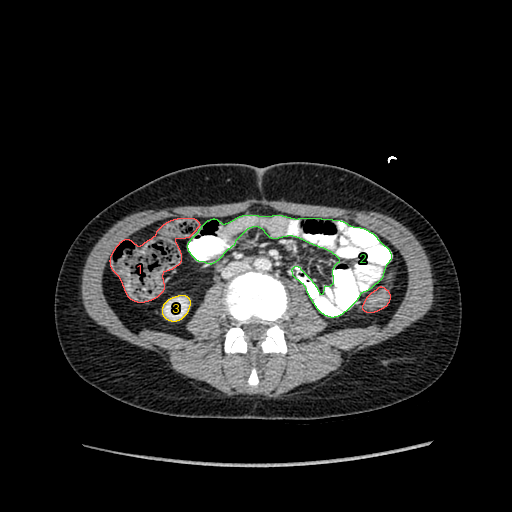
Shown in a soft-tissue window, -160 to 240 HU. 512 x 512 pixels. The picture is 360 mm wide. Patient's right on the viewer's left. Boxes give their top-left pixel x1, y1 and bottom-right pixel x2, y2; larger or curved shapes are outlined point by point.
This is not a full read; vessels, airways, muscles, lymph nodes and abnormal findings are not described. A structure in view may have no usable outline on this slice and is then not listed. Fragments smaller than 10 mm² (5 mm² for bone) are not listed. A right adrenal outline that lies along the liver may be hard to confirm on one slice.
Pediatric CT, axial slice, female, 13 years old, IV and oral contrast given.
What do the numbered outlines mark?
1: large intestine
2: small intestine
3: right kidney
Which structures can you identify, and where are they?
| Organ or tissue | Where |
|---|---|
| Small intestine | outline [242, 215, 340, 220, 373, 233, 389, 249, 391, 259, 377, 283, 362, 292, 342, 314, 330, 317, 316, 308, 303, 284, 291, 271, 294, 266, 300, 267, 321, 294, 324, 286, 333, 282, 332, 269, 339, 261, 322, 247, 291, 235, 271, 238, 261, 228, 253, 226, 211, 264, 198, 261, 190, 254, 187, 244, 207, 220, 214, 218, 224, 224] |
| Large intestine | outline [177, 218, 194, 218, 200, 224, 189, 237, 175, 239, 181, 253, 180, 263, 163, 272, 164, 289, 157, 297, 144, 302, 130, 299, 119, 277, 110, 266, 109, 260, 113, 250, 124, 239, 129, 239, 139, 246, 154, 236, 163, 224]; x1=362 y1=286 x2=390 y2=312 |
| Right kidney | x1=162 y1=295 x2=190 y2=321 |
| Skeleton | x1=224 y1=327 x2=246 y2=353; x1=226 y1=273 x2=286 y2=322; x1=248 y1=370 x2=258 y2=385; x1=261 y1=326 x2=286 y2=353 |
| Outer skin contour | outline [285, 162, 327, 164, 355, 172, 405, 201, 433, 227, 449, 253, 461, 297, 457, 346, 441, 375, 422, 392, 388, 407, 340, 417, 293, 420, 163, 415, 124, 403, 85, 381, 72, 368, 62, 350, 54, 316, 60, 269, 82, 229, 121, 197, 176, 170, 204, 164, 268, 166] |